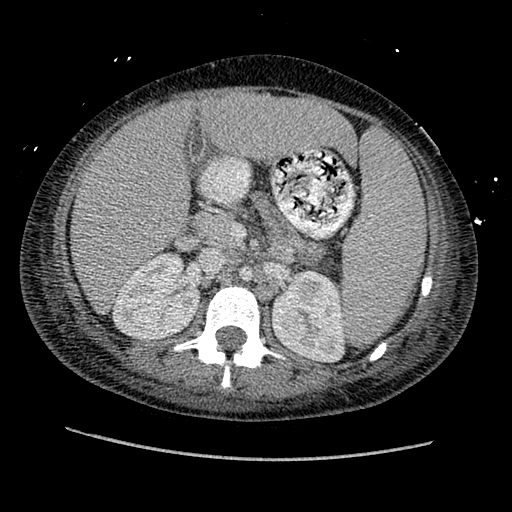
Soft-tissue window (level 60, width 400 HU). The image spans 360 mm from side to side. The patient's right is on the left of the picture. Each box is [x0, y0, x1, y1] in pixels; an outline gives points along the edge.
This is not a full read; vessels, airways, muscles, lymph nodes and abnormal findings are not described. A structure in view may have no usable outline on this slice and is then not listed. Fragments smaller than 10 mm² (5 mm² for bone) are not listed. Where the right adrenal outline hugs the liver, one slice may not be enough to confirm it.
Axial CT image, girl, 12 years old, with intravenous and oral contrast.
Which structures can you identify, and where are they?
[{"structure": "liver", "location": ["outline 232,93 296,96 330,106 355,130 356,167 354,169 338,150 326,145 287,151 266,163 253,161 231,149 215,150 210,144 203,117 194,113 181,150 190,194 187,229 169,247 139,263 115,294 108,315 99,315 78,283 70,247 72,209 88,164 117,130 158,104 181,98"]},
{"structure": "right kidney", "location": ["outline 164,252 175,252 183,258 185,274 200,295 195,314 180,331 161,339 141,340 125,335 116,327 112,318 115,299 140,265"]},
{"structure": "duodenum", "location": ["outline 190,227 198,236 201,244 192,250 181,251 174,244 189,231"]},
{"structure": "gallbladder", "location": ["outline 196,114 199,115 203,121 207,140 208,154 198,170 196,176 194,178 191,178 188,176 184,163 183,146 190,123"]},
{"structure": "stomach", "location": ["outline 219,153 238,156 246,161 251,168 251,182 248,191 239,202 218,204 205,198 198,190 196,182 200,170 212,156", "outline 316,147 327,148 339,156 355,188 355,202 349,217 336,233 325,239 309,237 287,220 274,199 268,179 272,164 278,157"]},
{"structure": "pancreas", "location": ["outline 201,212 227,218 229,220 230,225 229,233 226,236 221,237 212,237 202,233 196,225 196,216"]},
{"structure": "spinal canal", "location": ["outline 226,326 235,326 240,328 244,332 245,341 240,346 234,349 224,349 218,344 216,340 216,333 221,328"]},
{"structure": "small intestine", "location": ["outline 256,190 262,190 267,195 282,217 303,239 325,244 327,251 318,265 287,264 270,257 267,252 269,239 264,224 249,196"]},
{"structure": "left kidney", "location": ["outline 302,271 311,271 326,277 339,294 345,350 337,361 322,362 298,355 281,343 273,332 274,300 287,289 293,277"]},
{"structure": "spleen", "location": ["outline 372,124 394,137 411,160 424,197 427,237 423,267 408,306 386,334 363,349 349,345 346,340 341,248 360,210 362,177 358,167 358,146 363,132"]},
{"structure": "bones", "location": ["outline 229,287 244,288 253,295 257,304 258,334 262,345 280,357 266,353 261,357 259,365 253,368 237,365 234,362 234,355 241,353 247,334 236,325 226,325 216,330 215,345 216,349 224,355 222,364 205,363 198,357 199,351 195,347 174,349 175,346 193,340 203,332 210,302 220,290", "[221, 366, 229, 387]", "[370, 343, 385, 360]", "[422, 277, 431, 295]"]},
{"structure": "skin surface", "location": ["outline 249,54 277,54 315,62 353,78 389,99 434,142 475,223 477,286 463,333 450,353 431,372 373,407 340,415 277,422 220,421 153,409 101,389 69,369 39,336 24,305 20,287 20,248 24,227 44,176 69,140 99,112 148,82 213,60"]}]